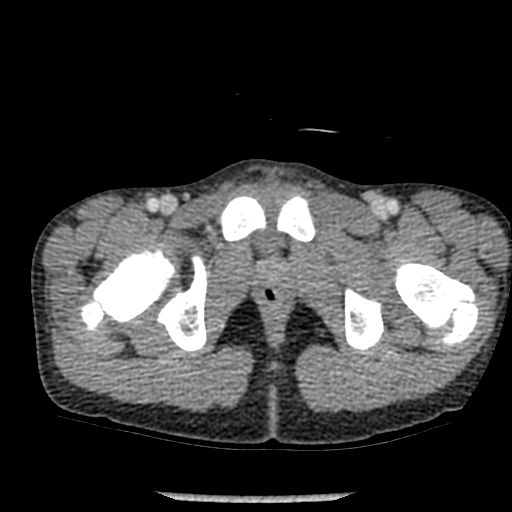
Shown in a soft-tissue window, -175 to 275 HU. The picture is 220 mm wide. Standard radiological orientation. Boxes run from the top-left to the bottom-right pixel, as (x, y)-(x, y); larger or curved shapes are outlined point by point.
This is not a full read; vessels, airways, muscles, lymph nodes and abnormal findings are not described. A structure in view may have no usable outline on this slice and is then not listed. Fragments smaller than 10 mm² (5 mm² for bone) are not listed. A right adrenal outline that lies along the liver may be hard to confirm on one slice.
Pediatric CT, axial slice, 5-year-old male, IV and oral contrast given.
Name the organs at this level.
Urinary bladder, rectum, prostate, right proximal femur and left proximal femur.
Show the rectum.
At (256, 282)-(288, 334); about 2.2 cm² on this slice.
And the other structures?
Urinary bladder: (252, 229)-(286, 257); about 1.5 cm² on this slice
Prostate: (255, 257)-(289, 281); about 1.4 cm² on this slice
Right proximal femur: outline (142, 251) (158, 251) (171, 263) (174, 269) (166, 286) (146, 308) (131, 319) (117, 321) (106, 313) (91, 331) (81, 317) (82, 308) (92, 300) (96, 288) (126, 257); about 7.6 cm² on this slice
Left proximal femur: outline (409, 263) (430, 266) (471, 289) (477, 310) (476, 322) (465, 338) (455, 343) (446, 343) (448, 321) (446, 320) (439, 327) (431, 327) (399, 295) (396, 289) (396, 275) (403, 265); about 7.5 cm² on this slice
Other bones: outline (195, 256) (201, 260) (206, 272) (207, 285) (203, 318) (206, 339) (199, 349) (188, 351) (176, 344) (170, 337) (165, 325) (160, 323) (157, 318) (163, 307) (178, 292) (183, 293) (190, 288) (195, 275) (193, 261); (222, 196)-(265, 241); (277, 196)-(314, 241); (345, 290)-(383, 350)
Outer skin contour: outline (250, 159) (296, 162) (360, 183) (419, 182) (451, 186) (484, 198) (510, 219) (511, 271) (507, 299) (510, 304) (479, 379) (458, 407) (413, 427) (348, 443) (231, 444) (177, 437) (79, 415) (62, 408) (49, 396) (38, 369) (31, 301) (32, 258) (47, 224) (68, 206) (93, 194) (119, 188) (191, 182)